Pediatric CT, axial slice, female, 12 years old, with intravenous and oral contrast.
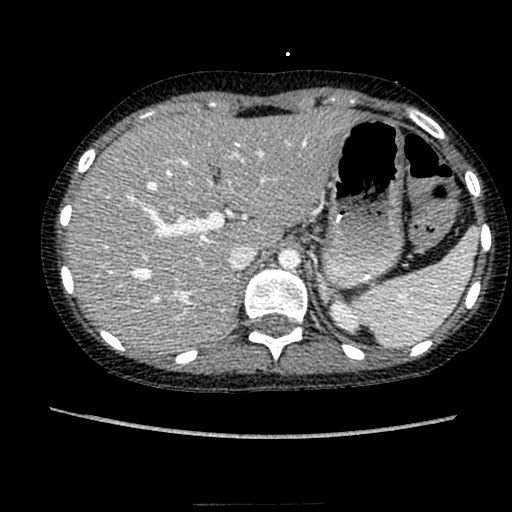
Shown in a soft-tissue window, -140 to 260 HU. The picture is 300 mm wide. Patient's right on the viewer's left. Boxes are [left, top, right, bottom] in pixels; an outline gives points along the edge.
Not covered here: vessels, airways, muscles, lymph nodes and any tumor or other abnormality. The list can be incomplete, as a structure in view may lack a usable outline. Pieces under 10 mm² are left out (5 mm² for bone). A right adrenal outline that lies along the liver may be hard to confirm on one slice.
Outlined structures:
- Vertebral canal: [258, 314, 291, 335]
- Liver: outline 327,108 361,110 367,116 355,121 342,134 325,187 314,208 298,223 288,227 243,271 233,315 216,340 194,350 151,353 124,343 92,317 76,289 70,270 70,219 88,171 113,140 139,124 165,115 250,118
- Spleen: outline 473,225 477,231 473,266 459,299 447,317 432,332 413,343 398,348 379,345 352,308 355,299 382,282 439,261
- Stomach: outline 376,119 390,122 401,133 403,248 395,263 380,276 362,285 340,288 329,281 323,265 336,159 348,129 358,122
- Large bowel: outline 406,131 418,133 438,151 452,169 460,192 459,209 451,228 438,243 423,251 414,248 408,236 414,202 409,199 407,190 404,151
- Left adrenal: outline 316,270 319,271 328,284 337,292 337,294 331,297 328,303 326,304 322,303 318,293 315,279
- Left kidney: [329, 299, 358, 333]
- Bone: [60, 206, 71, 225]; [62, 268, 73, 292]; [78, 150, 94, 171]; [102, 331, 121, 349]; [177, 351, 195, 363]; outline 265,270 284,270 296,276 302,282 305,287 307,301 305,312 300,319 294,319 278,312 270,312 255,317 251,317 248,314 245,304 246,289 251,279; outline 297,328 301,331 301,337 296,341 292,341 284,345 278,356 276,357 272,354 270,349 264,343 253,341 250,338 250,335 253,332 258,332 272,338 279,338 289,334; [344, 344, 363, 359]; outline 413,111 422,114 435,122 441,129 443,134 442,136 437,137 419,125 410,115 410,113; [412, 341, 430, 355]; [466, 172, 479, 195]; [466, 283, 479, 306]; [481, 226, 491, 249]
- Body surface (skin): outline 308,69 359,72 408,88 430,104 485,165 510,216 511,256 510,280 483,334 470,347 424,375 359,387 196,393 152,387 104,370 74,340 62,322 46,285 40,256 40,228 46,201 76,147 117,104 158,80 202,70 278,73